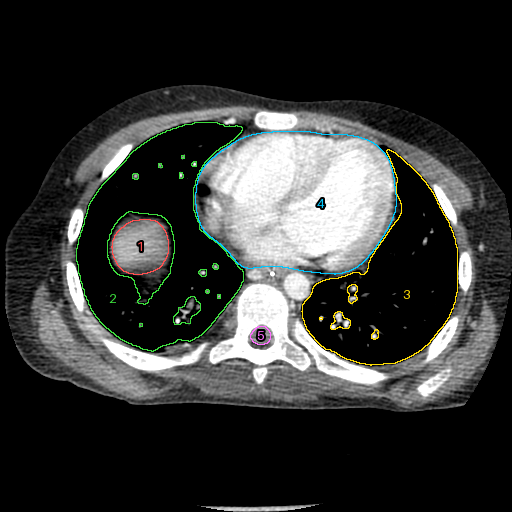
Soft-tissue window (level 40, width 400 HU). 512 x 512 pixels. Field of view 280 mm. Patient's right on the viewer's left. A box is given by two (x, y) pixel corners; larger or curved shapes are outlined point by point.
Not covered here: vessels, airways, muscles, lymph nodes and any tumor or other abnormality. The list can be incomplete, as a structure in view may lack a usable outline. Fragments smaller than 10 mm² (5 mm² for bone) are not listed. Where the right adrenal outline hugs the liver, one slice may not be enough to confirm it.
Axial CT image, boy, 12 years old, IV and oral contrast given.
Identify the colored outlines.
1: liver
2: right lung
3: left lung
4: heart
5: spinal canal
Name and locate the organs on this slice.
Spinal canal at (250, 326)-(270, 344). Right lung: outline (194, 122) (242, 127) (241, 132) (217, 150) (199, 171) (193, 188) (193, 209) (199, 228) (242, 269) (243, 281) (201, 335) (190, 341) (178, 339) (151, 351) (120, 339) (95, 316) (80, 281) (76, 248) (90, 201) (129, 154) (157, 134) with a hole (129, 211) (160, 215) (170, 225) (174, 241) (170, 272) (144, 304) (137, 301) (140, 296) (134, 280) (118, 274) (107, 256) (111, 230) with a hole (191, 296) (200, 304) (200, 309) (191, 316) (189, 323) (175, 324) (173, 317) (178, 308). Left lung: outline (387, 149) (395, 152) (421, 176) (449, 222) (457, 247) (457, 292) (449, 317) (427, 345) (395, 363) (370, 365) (346, 359) (321, 346) (306, 329) (301, 311) (316, 283) (352, 272) (363, 274) (370, 257) (398, 218) (401, 204) (396, 194) (397, 178) with a hole (352, 284) (357, 287) (354, 294) (357, 298) (351, 303) (347, 288) with a hole (338, 311) (350, 321) (347, 328) (330, 327). Heart at outline (272, 131) (358, 136) (376, 144) (387, 156) (394, 177) (395, 212) (376, 247) (357, 267) (335, 274) (281, 266) (243, 267) (201, 227) (195, 192) (204, 165) (236, 140). Esophagus: (268, 269)-(276, 277). Liver at outline (139, 219) (155, 220) (163, 227) (168, 239) (168, 253) (159, 268) (147, 273) (133, 274) (123, 271) (117, 265) (111, 246) (114, 235) (121, 227) (132, 220). Skeleton: outline (68, 263) (71, 263) (74, 266) (79, 280) (83, 297) (83, 306) (80, 311) (78, 310) (70, 294) (66, 275) (66, 265); (68, 210)-(82, 242); outline (128, 144) (131, 146) (131, 148) (125, 157) (107, 176) (103, 177) (104, 168) (117, 152) (123, 146); outline (105, 341) (113, 342) (139, 352) (154, 355) (176, 362) (185, 357) (190, 356) (203, 344) (204, 346) (199, 352) (197, 358) (190, 363) (175, 364) (170, 367) (158, 370) (145, 370) (134, 367) (119, 358) (110, 350) (106, 345); outline (252, 284) (271, 286) (284, 297) (288, 307) (287, 338) (309, 358) (310, 362) (304, 369) (283, 359) (274, 359) (264, 364) (237, 356) (227, 357) (214, 363) (210, 360) (210, 351) (220, 343) (232, 339) (236, 334) (238, 301) (244, 290) with a hole (260, 323) (268, 326) (274, 335) (274, 343) (265, 350) (254, 349) (247, 342) (248, 334); (254, 368)-(266, 382); outline (260, 112) (292, 114) (296, 118) (296, 123) (292, 127) (284, 129) (271, 129) (268, 127) (261, 127) (256, 123) (256, 115); outline (297, 321) (307, 334) (325, 351) (350, 364) (373, 370) (381, 374) (383, 377) (373, 383) (362, 383) (332, 375) (319, 369) (314, 356) (296, 338) (294, 330) (296, 328); (418, 373)-(443, 396); outline (453, 318) (457, 319) (457, 325) (450, 340) (435, 357) (427, 360) (432, 342) (446, 324); outline (434, 186) (438, 186) (449, 200) (456, 215) (456, 220) (454, 223) (446, 215) (442, 208) (436, 195); outline (464, 253) (466, 253) (469, 256) (471, 263) (471, 279) (469, 285) (465, 290) (460, 284) (458, 278) (460, 258). Outer skin contour: outline (184, 84) (220, 86) (294, 101) (348, 99) (388, 104) (439, 124) (475, 154) (495, 180) (510, 212) (510, 299) (487, 364) (463, 402) (453, 407) (423, 411) (280, 409) (211, 403) (140, 405) (47, 377) (25, 361) (14, 339) (2, 297) (1, 256) (10, 230) (35, 195) (58, 153) (81, 128) (132, 96).